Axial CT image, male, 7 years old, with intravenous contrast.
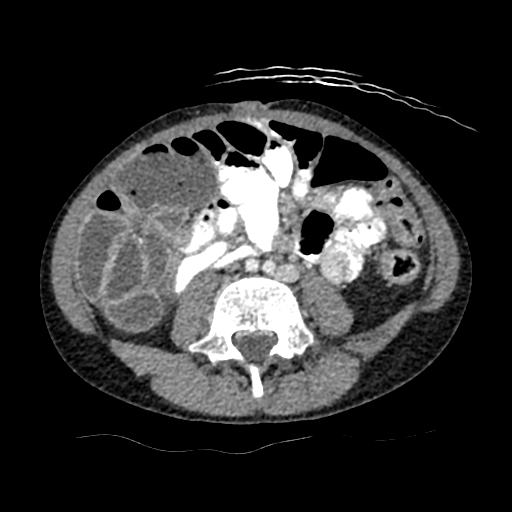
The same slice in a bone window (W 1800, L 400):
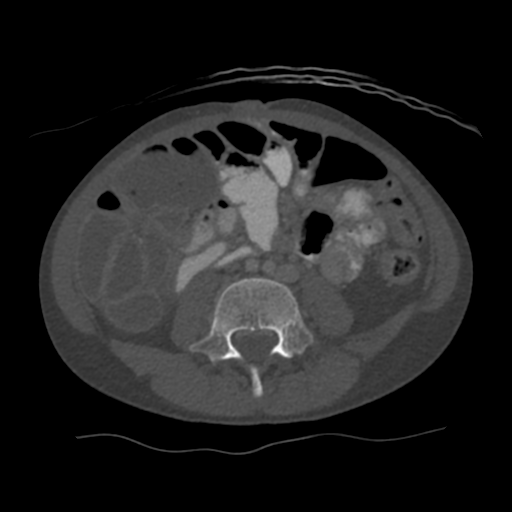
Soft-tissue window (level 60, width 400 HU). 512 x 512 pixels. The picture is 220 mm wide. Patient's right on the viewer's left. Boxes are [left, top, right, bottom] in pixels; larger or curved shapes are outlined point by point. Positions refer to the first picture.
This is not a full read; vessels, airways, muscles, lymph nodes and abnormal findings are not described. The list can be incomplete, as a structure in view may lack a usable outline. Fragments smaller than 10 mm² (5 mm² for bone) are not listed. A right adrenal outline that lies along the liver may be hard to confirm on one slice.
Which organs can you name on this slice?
Large intestine and small intestine.
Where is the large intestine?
Outline 183,134 203,147 213,160 215,191 208,201 188,209 170,233 165,270 169,296 161,323 142,333 121,331 103,317 78,283 74,266 78,229 95,197 123,161 157,142; outline 327,135 347,138 371,150 411,198 424,229 424,241 416,250 422,271 412,283 390,283 380,274 378,261 391,234 368,182 346,180 312,187 313,169.
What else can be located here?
- Small intestine: outline 246,117 276,118 322,132 321,147 308,179 310,188 318,190 351,182 366,183 388,236 371,248 362,273 348,283 334,284 315,264 290,251 278,250 249,257 222,270 209,267 198,274 176,300 170,302 171,290 166,274 172,236 182,219 190,211 208,203 218,189 215,159 191,134 223,120
- Skeleton: outline 249,278 266,278 286,286 295,298 312,341 301,353 295,352 285,358 277,353 270,354 278,342 273,330 243,329 235,331 230,337 242,359 219,359 213,362 206,354 192,351 189,347 209,333 216,300 224,288; [249, 365, 263, 397]
- Outer skin contour: outline 284,98 301,98 323,104 367,129 407,160 455,217 469,249 471,285 463,316 445,348 424,370 396,389 340,413 300,422 238,425 184,420 131,405 89,384 66,363 54,345 40,297 42,253 51,226 64,203 103,157 131,134 164,114 200,104